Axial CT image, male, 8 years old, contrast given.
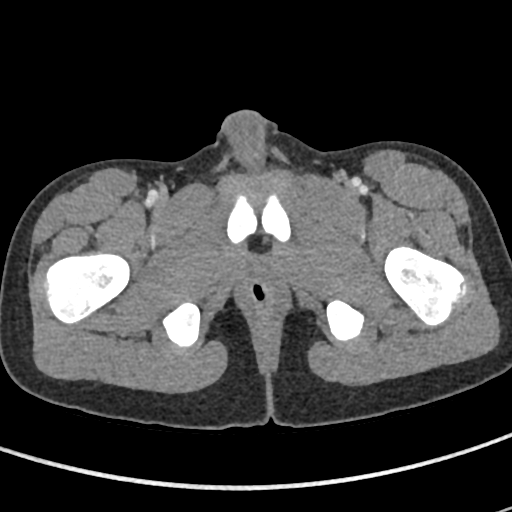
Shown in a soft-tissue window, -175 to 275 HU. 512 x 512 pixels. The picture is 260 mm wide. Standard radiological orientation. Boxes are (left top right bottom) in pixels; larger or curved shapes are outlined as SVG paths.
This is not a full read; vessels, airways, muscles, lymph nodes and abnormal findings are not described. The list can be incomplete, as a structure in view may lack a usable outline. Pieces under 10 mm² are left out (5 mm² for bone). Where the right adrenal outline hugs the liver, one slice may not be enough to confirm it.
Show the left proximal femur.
Outline M398 246L411 247L446 262L463 276L466 284L465 292L453 313L443 322L436 325L425 323L386 278L384 273L386 255Z.
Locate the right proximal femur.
Outline M101 253L118 255L127 262L129 266L127 285L84 318L70 324L60 321L50 308L45 290L48 268L65 257Z.
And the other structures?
Prostate: (247 254 270 278)
Rectum: (249 279 271 304)
Other bones: (164 303 199 346); (228 196 256 242); (262 196 289 241); (326 300 363 339)
Outer skin contour: outline M245 110L264 116L317 148L334 150L371 142H410L436 150L457 163L485 196L510 247V372L435 403L362 421L304 429L264 425L203 431L108 419L54 405L26 392L1 369V261L18 221L33 198L57 177L93 162L183 158L207 144L227 117Z